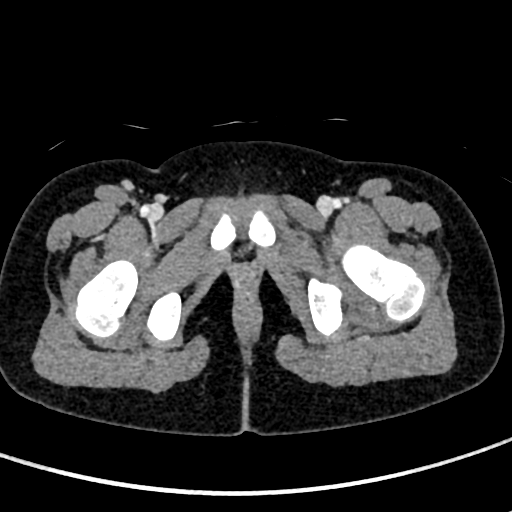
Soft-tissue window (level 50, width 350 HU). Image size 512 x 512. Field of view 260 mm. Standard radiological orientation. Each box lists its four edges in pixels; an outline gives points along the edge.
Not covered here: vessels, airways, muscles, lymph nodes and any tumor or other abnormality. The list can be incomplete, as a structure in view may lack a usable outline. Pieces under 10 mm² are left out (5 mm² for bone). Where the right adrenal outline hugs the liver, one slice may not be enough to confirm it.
CT, axial slice, female aged 5, with contrast.
Structures:
[{"structure": "right proximal femur", "location": ["outline (118, 260) (125, 260) (134, 266) (137, 273) (135, 291) (118, 328) (107, 336) (96, 335) (86, 330) (76, 318) (78, 294) (86, 283) (108, 265)"]},
{"structure": "left proximal femur", "location": ["outline (353, 245) (367, 245) (390, 260) (407, 265) (415, 271) (423, 284) (424, 294) (419, 307) (411, 316) (402, 320) (392, 319) (386, 312) (384, 301) (368, 295) (350, 278) (344, 270) (340, 257) (345, 249)"]},
{"structure": "other bones", "location": ["outline (171, 293) (174, 293) (178, 296) (181, 304) (179, 322) (174, 334) (170, 338) (160, 339) (155, 336) (150, 330) (148, 326) (148, 319) (155, 303) (162, 297)", "outline (224, 216) (226, 216) (231, 222) (235, 234) (232, 240) (226, 246) (221, 249) (216, 249) (212, 245) (212, 233) (221, 218)", "outline (257, 213) (261, 213) (267, 219) (274, 231) (274, 240) (269, 245) (261, 245) (253, 240) (250, 236) (250, 224)", "outline (313, 280) (332, 285) (340, 293) (339, 303) (341, 309) (341, 321) (338, 327) (328, 334) (320, 331) (312, 318) (308, 298) (308, 286)"]},
{"structure": "outer skin contour", "location": ["outline (222, 140) (279, 141) (349, 160) (399, 163) (429, 172) (447, 183) (477, 220) (497, 273) (505, 334) (501, 353) (490, 374) (465, 393) (385, 421) (306, 435) (223, 438) (147, 433) (79, 419) (33, 403) (2, 382) (1, 254) (37, 192) (62, 172) (89, 162) (127, 159) (154, 164) (187, 148)"]}]